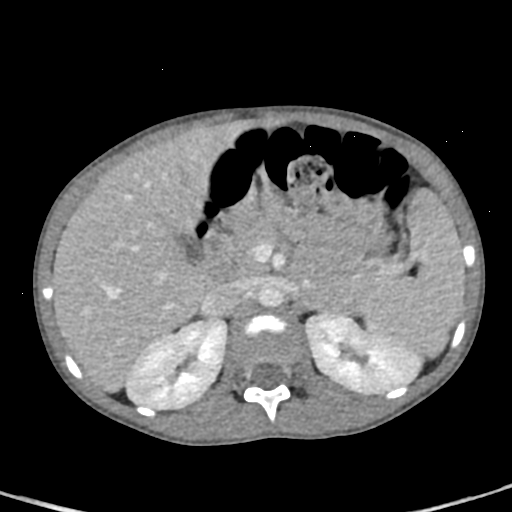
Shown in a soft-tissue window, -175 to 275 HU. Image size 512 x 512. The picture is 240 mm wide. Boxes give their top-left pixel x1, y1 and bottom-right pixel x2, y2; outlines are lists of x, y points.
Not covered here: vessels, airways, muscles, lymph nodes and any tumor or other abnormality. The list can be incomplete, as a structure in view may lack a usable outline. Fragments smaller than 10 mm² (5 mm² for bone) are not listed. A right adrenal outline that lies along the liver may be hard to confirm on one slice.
CT, axial slice, girl, 6 years old, with contrast.
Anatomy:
- Liver: outline [251, 118, 257, 122, 235, 133, 210, 160, 194, 221, 179, 242, 183, 260, 195, 267, 204, 280, 198, 308, 184, 323, 159, 332, 139, 349, 116, 392, 103, 391, 84, 374, 55, 319, 52, 272, 64, 227, 93, 184, 135, 152, 183, 132]
- Right kidney: outline [198, 320, 223, 320, 227, 326, 221, 365, 209, 387, 193, 403, 176, 409, 156, 409, 134, 403, 127, 395, 126, 380, 138, 355, 161, 334, 175, 332]
- Gallbladder: x1=182 y1=236 x2=202 y2=264
- Large intestine: outline [281, 120, 362, 131, 396, 148, 408, 159, 413, 171, 411, 192, 399, 214, 383, 225, 368, 226, 302, 206, 253, 207, 233, 220, 217, 225, 198, 241, 191, 230, 200, 209, 206, 175, 216, 154, 242, 130]
- Duodenum: x1=202 y1=232 x2=239 y2=288
- Small intestine: outline [283, 206, 295, 210, 362, 253, 385, 252, 387, 262, 369, 271, 321, 272, 304, 266, 292, 245, 280, 235, 253, 233, 240, 237, 229, 228, 232, 222, 250, 210, 271, 210]
- Pancreas: outline [253, 235, 281, 238, 293, 250, 299, 264, 312, 272, 327, 275, 375, 272, 375, 281, 365, 298, 363, 315, 356, 317, 344, 312, 321, 311, 308, 306, 300, 297, 300, 285, 287, 274, 288, 261, 285, 254, 273, 245, 258, 244, 250, 249, 251, 256, 256, 261, 269, 265, 268, 271, 244, 276, 236, 273, 233, 268, 234, 253, 245, 239]
- Spinal canal: x1=251 y1=358 x2=284 y2=388
- Stomach: outline [298, 208, 328, 214, 370, 229, 378, 229, 387, 226, 393, 232, 394, 241, 387, 249, 382, 251, 362, 251, 318, 224]
- Left kidney: outline [322, 313, 352, 318, 370, 334, 422, 357, 424, 362, 420, 371, 401, 387, 373, 394, 354, 391, 330, 379, 314, 363, 305, 328, 307, 318]
- Spleen: outline [422, 187, 434, 193, 449, 213, 460, 241, 465, 268, 464, 300, 459, 319, 449, 330, 450, 337, 445, 347, 434, 357, 375, 335, 366, 323, 368, 299, 379, 284, 393, 278, 415, 278, 418, 275, 420, 264, 409, 255, 411, 230, 406, 215, 411, 197]
- Skeleton: x1=43 y1=288 x2=52 y2=298; x1=66 y1=356 x2=81 y2=377; x1=137 y1=407 x2=154 y2=416; outline [282, 384, 287, 388, 289, 396, 285, 399, 280, 400, 277, 403, 275, 415, 272, 420, 260, 403, 256, 401, 250, 402, 244, 398, 244, 392, 249, 387, 258, 387, 265, 391, 269, 391, 275, 389]; x1=246 y1=315 x2=285 y2=333; x1=387 y1=387 x2=406 y2=398; x1=452 y1=322 x2=464 y2=346; x1=463 y1=246 x2=474 y2=265
- Outer skin contour: outline [266, 105, 316, 106, 359, 114, 415, 138, 444, 163, 469, 204, 481, 239, 485, 286, 479, 324, 461, 364, 438, 389, 403, 413, 373, 428, 319, 439, 270, 438, 209, 446, 159, 439, 100, 413, 79, 398, 57, 372, 44, 346, 34, 307, 32, 281, 38, 239, 50, 208, 66, 184, 94, 159, 124, 139, 184, 114]